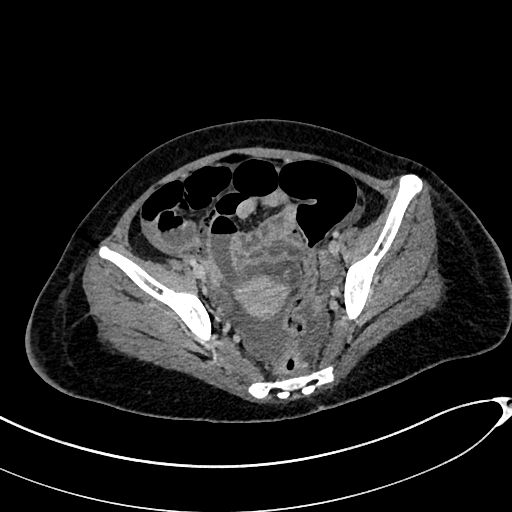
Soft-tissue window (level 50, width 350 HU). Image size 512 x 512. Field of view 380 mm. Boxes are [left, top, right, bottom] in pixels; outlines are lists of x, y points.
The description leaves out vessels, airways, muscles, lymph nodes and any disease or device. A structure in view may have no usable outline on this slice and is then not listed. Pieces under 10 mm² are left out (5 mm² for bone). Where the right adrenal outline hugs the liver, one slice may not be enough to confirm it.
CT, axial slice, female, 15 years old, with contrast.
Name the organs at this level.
Small intestine, large intestine, rectum and uterus and cervix.
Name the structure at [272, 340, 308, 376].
Rectum.
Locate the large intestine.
Outline 298,159 319,160 351,174 364,192 365,207 356,222 334,229 317,246 317,284 305,309 306,332 301,338 293,339 285,333 282,321 302,281 301,255 305,240 295,223 294,200 279,187 278,176 283,164.
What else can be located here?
- Small intestine: outline 249,156 269,160 277,166 277,186 293,202 294,225 303,241 299,256 301,278 289,290 277,278 266,273 248,275 239,280 231,292 232,312 224,313 212,305 200,260 192,255 170,255 153,246 141,231 139,211 143,201 169,180 207,164 235,163
- Uterus and cervix: [234, 275, 286, 318]
- Bones: outline 102,247 106,247 126,257 167,288 177,293 190,293 197,297 205,308 210,321 209,338 203,340 198,337 173,309 143,290 112,261 102,257 99,253; outline 329,367 331,367 332,369 331,373 333,378 330,381 316,386 308,394 303,393 301,387 295,388 292,391 290,391 287,397 285,398 281,398 278,396 278,394 283,389 282,387 270,387 267,394 259,398 254,396 249,391 250,387 256,383 273,384 276,382 281,382 293,378 304,376 306,377; outline 408,175 416,176 421,181 421,188 407,204 392,242 377,263 370,282 370,289 361,311 354,318 350,318 344,301 344,287 348,270 353,264 363,259 374,247 398,193 400,179
- Skin surface: outline 255,119 289,120 334,130 417,162 437,175 479,219 510,269 509,333 483,353 440,363 366,397 303,417 266,423 150,417 73,397 47,383 28,359 26,329 40,292 85,216 131,166 165,142 201,128